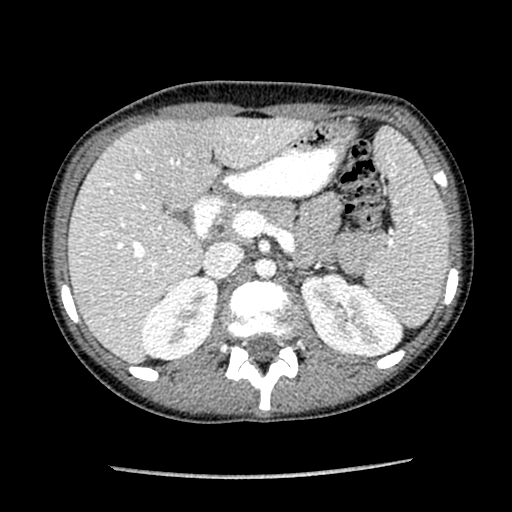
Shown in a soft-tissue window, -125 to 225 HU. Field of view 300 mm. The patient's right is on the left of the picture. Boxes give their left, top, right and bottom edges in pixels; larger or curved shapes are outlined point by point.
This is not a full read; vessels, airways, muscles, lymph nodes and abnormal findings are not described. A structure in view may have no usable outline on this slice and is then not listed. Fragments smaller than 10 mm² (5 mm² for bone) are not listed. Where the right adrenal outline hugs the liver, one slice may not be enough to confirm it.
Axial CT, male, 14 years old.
Anatomy:
The liver is at outline (213, 117) (289, 118) (313, 123) (270, 154) (248, 165) (236, 167) (217, 159) (219, 172) (201, 195) (184, 209) (161, 208) (195, 235) (201, 245) (202, 258) (195, 273) (172, 286) (148, 309) (140, 326) (145, 358) (139, 363) (132, 363) (108, 350) (92, 334) (80, 314) (68, 265) (72, 213) (89, 171) (103, 152) (124, 134) (158, 120); area 93.6 cm². Right kidney at outline (195, 277) (208, 278) (217, 287) (209, 335) (185, 357) (161, 359) (149, 355) (142, 335) (147, 314) (178, 284); area 15.6 cm². Gallbladder: left=168, top=208, right=192, bottom=225. Duodenum: outline (216, 182) (228, 193) (239, 199) (218, 215) (209, 234) (204, 240) (202, 240) (198, 237) (193, 229) (194, 214) (192, 205); area 4.7 cm². Pancreas: outline (250, 199) (294, 201) (295, 216) (292, 225) (289, 227) (282, 227) (267, 219) (257, 209) (244, 207) (239, 209) (233, 215) (232, 227) (238, 234) (250, 238) (252, 240) (251, 243) (249, 245) (241, 245) (224, 239) (212, 242) (206, 248) (204, 244) (210, 237) (220, 216) (237, 203); left=335, top=231, right=386, bottom=276; area 12.2 cm². Stomach: outline (332, 119) (349, 120) (354, 129) (335, 173) (318, 191) (301, 197) (244, 197) (220, 183) (219, 179) (223, 175) (265, 161) (314, 126); area 19.7 cm². Vertebral canal: left=246, top=336, right=281, bottom=363. Small bowel at outline (327, 192) (334, 192) (341, 199) (340, 222) (332, 239) (334, 264) (330, 266) (316, 262) (299, 269) (293, 263) (297, 244) (294, 230) (299, 207) (306, 200); area 9.8 cm². Left kidney at outline (327, 274) (336, 275) (349, 285) (361, 286) (374, 296) (402, 326) (401, 338) (397, 344) (382, 353) (355, 355) (326, 343) (306, 304) (303, 285) (308, 278); area 18.8 cm². Large bowel at outline (356, 137) (364, 138) (369, 143) (371, 160) (384, 181) (387, 210) (383, 224) (376, 229) (363, 229) (358, 227) (354, 221) (344, 219) (345, 194) (336, 187) (336, 180) (348, 161) (349, 148); area 11.0 cm². The spleen is at outline (386, 124) (404, 136) (417, 152) (437, 193) (449, 232) (449, 262) (441, 293) (425, 321) (414, 326) (406, 324) (392, 312) (365, 282) (367, 266) (387, 254) (397, 239) (389, 184) (379, 170) (372, 150) (376, 133); area 35.5 cm². Bone at outline (63, 286) (66, 286) (68, 288) (72, 297) (78, 317) (77, 321) (74, 321) (69, 316) (64, 307) (61, 295) (61, 289); left=129, top=367, right=157, bottom=380; outline (235, 347) (238, 347) (247, 353) (247, 361) (257, 370) (262, 378) (269, 371) (270, 366) (281, 358) (279, 356) (281, 350) (286, 347) (292, 349) (297, 360) (298, 369) (293, 377) (281, 375) (277, 379) (270, 392) (269, 409) (264, 410) (260, 408) (261, 391) (249, 380) (245, 378) (235, 380) (227, 377) (226, 372) (230, 364) (231, 351); left=229, top=281, right=287, bottom=336; left=377, top=351, right=404, bottom=368; left=434, top=172, right=446, bottom=185; left=444, top=269, right=458, bottom=303. The body surface (skin) is at outline (205, 80) (307, 82) (394, 95) (416, 107) (444, 140) (459, 167) (471, 207) (474, 234) (471, 285) (463, 310) (446, 340) (426, 365) (398, 389) (356, 409) (317, 419) (184, 423) (145, 411) (116, 395) (83, 365) (66, 342) (48, 302) (42, 268) (44, 211) (62, 161) (87, 130) (116, 110) (163, 88).